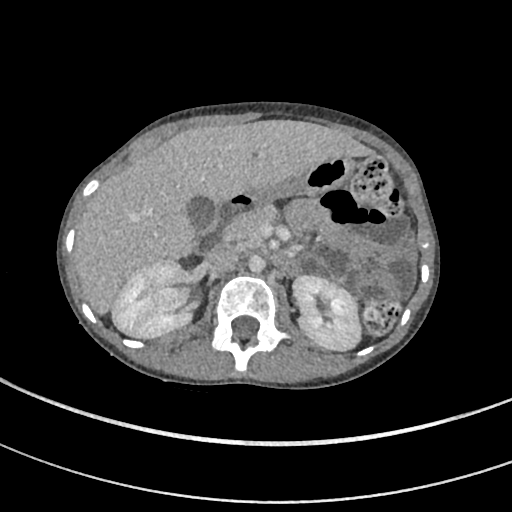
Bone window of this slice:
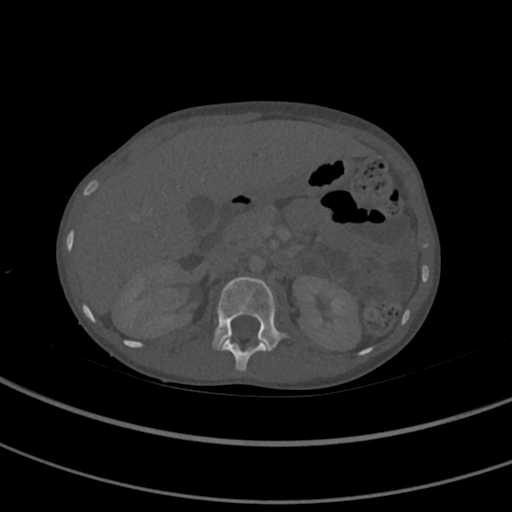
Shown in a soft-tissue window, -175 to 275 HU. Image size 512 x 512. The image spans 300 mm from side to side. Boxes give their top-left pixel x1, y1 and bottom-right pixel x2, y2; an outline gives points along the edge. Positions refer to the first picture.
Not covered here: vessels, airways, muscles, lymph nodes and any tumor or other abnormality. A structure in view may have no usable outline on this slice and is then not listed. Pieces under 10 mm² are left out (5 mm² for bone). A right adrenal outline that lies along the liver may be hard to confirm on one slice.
Transverse CT slice, 9-year-old female, contrast given.
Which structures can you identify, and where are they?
[{"structure": "liver", "location": ["outline [280, 119, 334, 128, 362, 142, 373, 152, 326, 157, 292, 177, 247, 187, 223, 200, 205, 192, 188, 194, 183, 210, 193, 234, 193, 249, 184, 255, 141, 263, 123, 279, 107, 311, 96, 312, 84, 298, 78, 280, 75, 238, 84, 207, 103, 183, 118, 170, 185, 130]"]},
{"structure": "right kidney", "location": ["outline [159, 261, 172, 261, 185, 270, 192, 319, 187, 324, 157, 337, 133, 337, 113, 324, 112, 304, 131, 275, 140, 268]"]},
{"structure": "gallbladder", "location": ["x1=184 y1=195 x2=217 y2=233"]},
{"structure": "duodenum", "location": ["outline [237, 194, 243, 194, 252, 198, 254, 202, 254, 207, 252, 209, 239, 213, 227, 222, 223, 231, 223, 242, 217, 249, 209, 253, 198, 252, 196, 250, 196, 238, 205, 235, 214, 227, 219, 218, 219, 210, 221, 206]"]},
{"structure": "pancreas", "location": ["x1=225 y1=205 x2=276 y2=251"]},
{"structure": "spinal canal", "location": ["x1=232 y1=316 x2=258 y2=338"]},
{"structure": "stomach", "location": ["outline [333, 157, 352, 158, 354, 161, 353, 170, 350, 176, 340, 185, 335, 185, 315, 195, 290, 196, 258, 206, 255, 197, 245, 192, 249, 188, 270, 186, 292, 180, 314, 164]"]},
{"structure": "small intestine", "location": ["outline [338, 188, 345, 188, 358, 206, 376, 208, 390, 220, 405, 216, 411, 222, 417, 245, 417, 275, 414, 289, 406, 299, 360, 297, 331, 277, 308, 272, 288, 277, 272, 263, 272, 255, 294, 237, 293, 230, 284, 219, 284, 207, 294, 200, 316, 198]"]},
{"structure": "left kidney", "location": ["outline [301, 275, 319, 276, 331, 280, 352, 296, 360, 328, 360, 340, 356, 346, 341, 351, 329, 349, 318, 344, 302, 331, 298, 323, 300, 305, 293, 294, 293, 282]"]},
{"structure": "large intestine", "location": ["x1=349 y1=155 x2=406 y2=217", "x1=361 y1=298 x2=403 y2=337"]},
{"structure": "bones", "location": ["x1=66 y1=230 x2=74 y2=251", "x1=82 y1=304 x2=95 y2=322", "x1=83 y1=180 x2=98 y2=195", "x1=123 y1=340 x2=142 y2=347", "outline [240, 276, 261, 279, 271, 290, 275, 306, 275, 328, 287, 336, 282, 337, 271, 350, 260, 350, 253, 353, 247, 360, 246, 368, 242, 371, 236, 368, 235, 358, 230, 351, 216, 349, 212, 345, 214, 332, 218, 325, 217, 307, 222, 289, 231, 280] with a hole [245, 313, 252, 315, 260, 323, 257, 333, 259, 342, 255, 347, 242, 351, 236, 343, 230, 341, 232, 334, 230, 322, 236, 316]", "x1=358 y1=347 x2=372 y2=355", "x1=401 y1=309 x2=409 y2=324", "x1=422 y1=265 x2=428 y2=282"]},
{"structure": "skin surface", "location": ["outline [260, 101, 312, 104, 350, 114, 384, 131, 406, 152, 421, 178, 437, 232, 439, 276, 433, 301, 417, 331, 395, 354, 359, 377, 337, 385, 300, 390, 247, 384, 200, 386, 172, 383, 146, 375, 104, 349, 79, 322, 66, 298, 56, 257, 58, 231, 66, 206, 78, 185, 95, 167, 157, 119, 198, 106]"]}]